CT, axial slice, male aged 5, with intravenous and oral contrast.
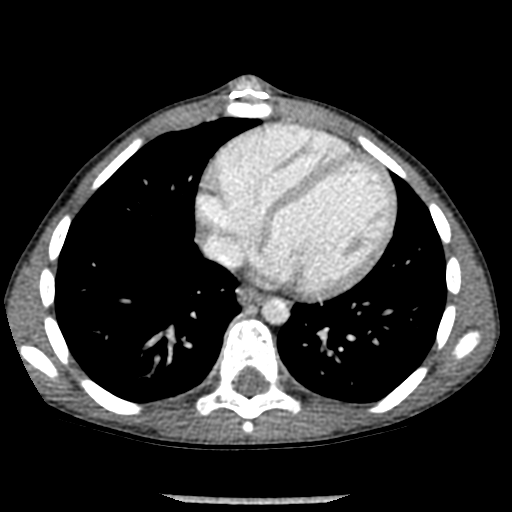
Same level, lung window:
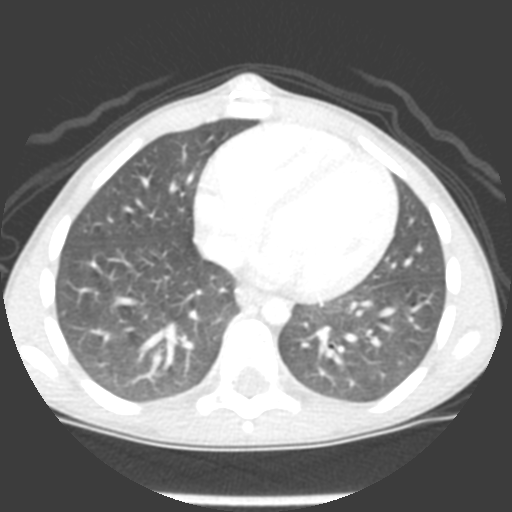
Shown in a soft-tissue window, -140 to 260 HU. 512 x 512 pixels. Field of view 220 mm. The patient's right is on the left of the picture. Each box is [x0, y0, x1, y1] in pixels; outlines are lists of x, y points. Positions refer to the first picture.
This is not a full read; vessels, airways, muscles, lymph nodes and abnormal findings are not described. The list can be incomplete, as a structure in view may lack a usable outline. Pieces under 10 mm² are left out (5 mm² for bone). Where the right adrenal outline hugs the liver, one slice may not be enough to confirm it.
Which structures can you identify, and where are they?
| Structure | Location |
|---|---|
| Spinal canal | [234, 366, 264, 393] |
| Right lung | outline 221,118 244,118 253,120 254,125 228,139 207,160 193,199 193,242 205,259 221,266 235,279 233,292 239,311 227,323 217,357 200,382 166,397 131,401 92,379 66,342 58,323 55,303 60,253 70,226 81,209 141,148 163,134 188,130 with a hole 170,323 176,327 176,333 185,335 193,347 188,350 178,343 174,348 174,358 167,366 164,339 145,351 141,347 149,337 with a hole 157,352 162,359 148,377 146,374 |
| Left lung | outline 394,176 403,180 427,208 443,251 445,303 435,337 418,366 382,397 359,402 323,395 301,383 290,372 278,351 278,334 290,318 295,304 322,306 358,284 382,257 394,235 398,216 with a hole 325,325 330,328 328,346 334,350 339,345 344,348 339,364 319,351 315,332 |
| Heart | outline 272,121 313,126 354,144 382,164 393,183 395,218 383,252 356,283 325,299 304,300 259,287 209,258 196,242 196,195 211,159 232,139 |
| Esophagus | [236, 285, 265, 304] |
| Bones | outline 23,346 30,346 42,352 54,366 56,374 50,377 32,365 21,353 21,348; [39, 270, 54, 305]; outline 47,318 52,319 56,323 65,342 67,348 67,360 65,362 63,362 57,356 48,339 44,326; [49, 217, 69, 258]; outline 86,380 93,382 112,395 131,403 137,408 137,412 132,414 120,414 106,409 100,405 86,391 83,386 83,382; outline 135,140 140,140 140,143 136,150 102,183 95,187 93,184 98,175; outline 245,320 259,321 267,328 277,362 277,377 270,381 254,366 247,364 230,381 231,389 251,399 267,393 273,385 298,403 300,408 295,413 291,409 273,407 256,417 245,418 226,407 215,408 206,414 199,411 198,401 213,393 221,384 221,362 228,332 237,323; [227, 102, 271, 117]; [244, 423, 252, 431]; outline 361,137 371,142 389,156 404,171 405,174 403,176 399,175 373,156 364,148 360,142 359,139; outline 419,369 425,370 424,376 411,392 399,403 382,412 374,412 371,410 378,406 389,394 409,376; [430, 204, 450, 241]; [437, 306, 455, 347]; [446, 258, 460, 292]; [456, 332, 477, 357] |
| Skin surface | outline 244,76 259,78 293,94 357,116 399,144 437,180 470,229 491,277 498,330 486,363 463,387 421,413 378,429 309,443 265,446 166,442 102,427 59,410 42,395 30,376 4,309 4,291 18,259 70,180 113,139 161,108 |